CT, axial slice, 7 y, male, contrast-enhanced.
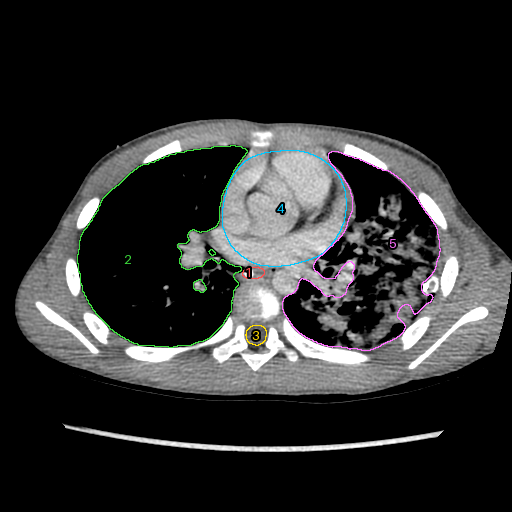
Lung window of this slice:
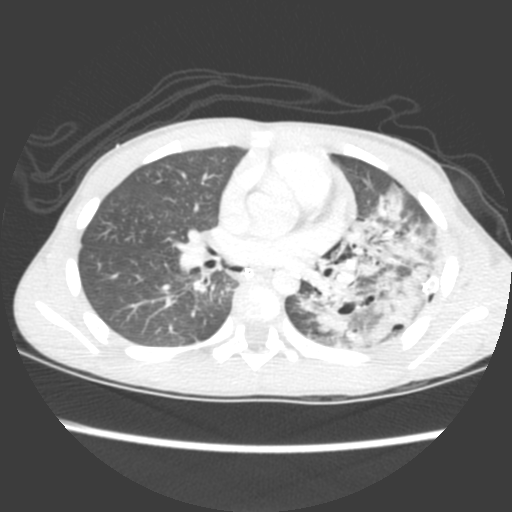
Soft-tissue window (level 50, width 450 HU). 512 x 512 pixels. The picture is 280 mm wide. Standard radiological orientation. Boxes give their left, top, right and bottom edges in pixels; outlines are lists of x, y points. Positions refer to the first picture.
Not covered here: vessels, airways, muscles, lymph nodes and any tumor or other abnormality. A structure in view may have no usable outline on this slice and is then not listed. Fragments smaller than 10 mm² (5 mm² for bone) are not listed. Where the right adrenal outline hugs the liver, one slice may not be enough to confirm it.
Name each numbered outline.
1: esophagus
2: right lung
3: spinal canal
4: heart
5: left lung
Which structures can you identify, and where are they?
- Spinal canal: left=245, top=325, right=266, bottom=345
- Right lung: outline (230, 145) (241, 146) (247, 152) (223, 191) (217, 225) (207, 231) (191, 230) (187, 235) (189, 240) (177, 246) (181, 251) (179, 262) (186, 269) (201, 266) (210, 258) (218, 263) (223, 259) (241, 267) (233, 275) (238, 285) (233, 291) (231, 311) (209, 338) (191, 345) (138, 345) (125, 339) (95, 313) (82, 291) (77, 254) (83, 230) (102, 198) (138, 166) (176, 152) with a hole (199, 279) (206, 288) (202, 292) (193, 287); left=208, top=249, right=215, bottom=255
- Left lung: outline (331, 151) (359, 158) (396, 175) (414, 193) (437, 228) (439, 256) (434, 271) (421, 285) (425, 294) (432, 295) (431, 301) (415, 314) (409, 305) (403, 305) (397, 313) (405, 325) (403, 332) (370, 350) (317, 343) (299, 333) (282, 309) (283, 298) (296, 289) (301, 278) (310, 281) (325, 295) (335, 297) (345, 293) (353, 278) (354, 265) (350, 261) (335, 278) (324, 278) (313, 268) (315, 260) (342, 234) (352, 210) (350, 190) (328, 159)
- Heart: outline (280, 150) (308, 152) (335, 170) (345, 190) (345, 217) (336, 238) (320, 255) (290, 265) (259, 265) (241, 256) (230, 245) (222, 227) (223, 201) (230, 179) (245, 160)
- Esophagus: left=242, top=267, right=264, bottom=278
- Bones: outline (37, 301) (40, 301) (46, 305) (72, 325) (98, 351) (96, 353) (91, 352) (69, 330) (50, 321) (43, 315) (36, 306); left=65, top=260, right=79, bottom=295; outline (95, 198) (98, 200) (98, 204) (91, 218) (83, 227) (78, 227) (77, 219) (80, 212) (90, 200); outline (86, 313) (91, 313) (95, 315) (106, 326) (108, 331) (106, 334) (105, 343) (99, 341) (86, 325) (84, 321) (84, 315); left=127, top=346, right=185, bottom=362; outline (175, 140) (177, 140) (180, 143) (181, 149) (179, 151) (167, 153) (151, 161) (144, 161) (144, 159) (148, 155); left=206, top=318, right=232, bottom=343; outline (239, 325) (242, 325) (244, 327) (244, 339) (247, 344) (246, 348) (235, 351) (227, 359) (220, 362) (213, 355) (214, 349) (219, 348) (223, 344) (232, 339) (235, 336) (235, 330); left=236, top=289, right=278, bottom=324; outline (270, 328) (273, 328) (277, 332) (278, 339) (282, 342) (283, 345) (279, 347) (277, 351) (267, 361) (264, 362) (256, 370) (254, 370) (247, 363) (242, 355) (263, 354) (269, 352) (270, 350) (266, 346) (266, 342) (268, 339); left=255, top=132, right=271, bottom=139; outline (284, 319) (287, 320) (297, 333) (316, 344) (329, 348) (344, 349) (357, 352) (363, 355) (365, 358) (358, 365) (329, 362) (317, 357) (306, 356) (294, 346) (285, 335) (283, 330); left=287, top=351, right=297, bottom=361; outline (346, 144) (350, 144) (371, 154) (383, 162) (386, 165) (386, 167) (384, 169) (359, 157) (344, 153) (344, 147); outline (422, 317) (429, 318) (428, 325) (425, 331) (411, 347) (405, 349) (402, 339) (404, 332) (413, 323); outline (480, 306) (484, 307) (488, 311) (485, 317) (479, 320) (466, 322) (460, 325) (415, 367) (409, 367) (409, 365) (414, 360) (434, 344) (463, 315) (475, 307); outline (421, 193) (429, 196) (443, 214) (446, 222) (446, 226) (444, 228) (431, 217) (422, 205) (419, 199) (419, 195); left=440, top=257, right=458, bottom=295
- Skin surface: outline (204, 119) (297, 122) (352, 128) (399, 140) (430, 158) (441, 169) (470, 215) (510, 255) (510, 301) (490, 351) (472, 364) (445, 375) (372, 393) (325, 396) (218, 396) (167, 391) (108, 379) (56, 361) (39, 351) (20, 329) (15, 312) (16, 295) (24, 274) (88, 172) (107, 153) (134, 138) (173, 124)